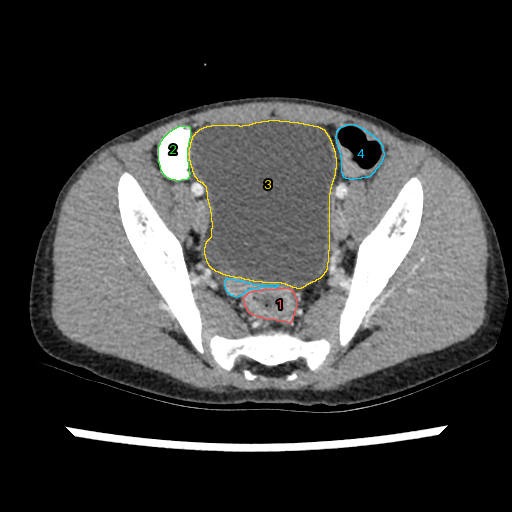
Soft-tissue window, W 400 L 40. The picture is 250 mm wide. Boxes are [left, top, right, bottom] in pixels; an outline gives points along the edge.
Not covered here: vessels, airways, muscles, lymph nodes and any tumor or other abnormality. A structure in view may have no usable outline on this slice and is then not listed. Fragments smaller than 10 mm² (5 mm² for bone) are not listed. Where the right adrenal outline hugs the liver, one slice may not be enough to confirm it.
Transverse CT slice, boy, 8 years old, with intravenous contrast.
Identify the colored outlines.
1: rectum
2: small intestine
3: urinary bladder
4: large intestine
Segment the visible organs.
[{"structure": "small intestine", "location": ["[158, 125, 190, 180]"], "area": "3.5 cm²"},
{"structure": "urinary bladder", "location": ["outline 268,120 318,126 325,130 335,151 336,168 329,194 327,269 320,278 301,288 222,274 208,265 204,254 212,222 206,187 194,176 189,160 192,136 206,126 241,126"], "area": "48.1 cm²"},
{"structure": "large intestine", "location": ["outline 226,278 240,280 253,284 278,285 275,287 251,288 239,296 233,296 230,295 225,289 224,280", "[335, 124, 384, 179]"], "area": "6.1 cm²"},
{"structure": "rectum", "location": ["[243, 288, 296, 323]"], "area": "3.6 cm²"},
{"structure": "bones", "location": ["outline 124,173 137,182 181,246 191,292 201,320 202,352 167,308 167,302 127,238 118,200 118,182", "outline 276,334 287,335 302,342 323,339 329,344 329,351 315,369 311,369 307,359 301,355 292,360 269,365 241,353 234,358 232,366 226,369 215,360 210,347 210,340 214,336 237,340", "outline 414,177 420,182 423,193 422,214 416,236 400,264 370,304 353,335 342,345 340,318 349,296 359,246 378,225 405,184"]},
{"structure": "skin surface", "location": ["outline 261,96 320,100 375,116 434,146 464,173 489,216 510,279 510,298 501,325 485,354 416,387 362,403 335,406 218,405 172,399 121,385 61,362 42,348 30,320 34,260 58,195 75,169 109,140 163,116 207,103"]}]